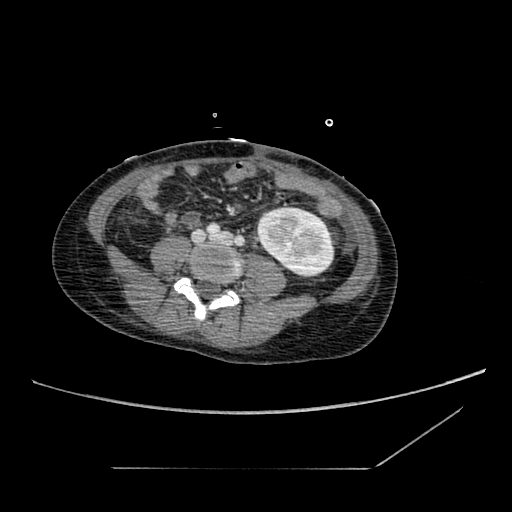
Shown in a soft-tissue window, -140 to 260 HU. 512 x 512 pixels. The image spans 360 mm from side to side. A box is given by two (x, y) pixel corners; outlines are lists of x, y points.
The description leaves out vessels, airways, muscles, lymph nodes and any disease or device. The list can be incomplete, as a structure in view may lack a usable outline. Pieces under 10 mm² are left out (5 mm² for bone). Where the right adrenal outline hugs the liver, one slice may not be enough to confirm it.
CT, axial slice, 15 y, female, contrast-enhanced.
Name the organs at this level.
Small intestine and left kidney.
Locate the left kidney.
Outline (282, 207) (302, 209) (317, 216) (325, 224) (333, 241) (334, 252) (331, 262) (323, 271) (312, 275) (294, 273) (267, 252) (261, 244) (257, 233) (259, 219) (266, 212).
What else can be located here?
Small intestine: outline (167, 166) (173, 166) (173, 173) (162, 179) (157, 187) (155, 199) (159, 205) (165, 210) (172, 209) (176, 211) (176, 218) (172, 224) (169, 224) (159, 216) (152, 213) (143, 204) (138, 194) (138, 186) (141, 181) (150, 174); (182, 210)-(201, 226); (183, 164)-(202, 177); outline (242, 159) (266, 162) (319, 184) (329, 191) (339, 203) (339, 215) (336, 218) (328, 218) (319, 214) (314, 208) (313, 198) (310, 194) (296, 189) (279, 188) (275, 181) (275, 176) (262, 167) (260, 167) (254, 175) (245, 177) (234, 183) (229, 183) (224, 173) (235, 160)
Skeleton: outline (182, 278) (189, 279) (190, 287) (197, 296) (199, 302) (205, 307) (205, 315) (203, 319) (199, 319) (195, 316) (195, 304) (188, 299) (183, 293) (179, 293) (174, 288) (175, 283); outline (229, 291) (234, 292) (238, 297) (239, 301) (236, 304) (232, 306) (221, 306) (215, 309) (209, 308) (210, 304) (215, 299) (220, 298) (223, 295) (226, 295)
Outer skin contour: outline (230, 138) (310, 158) (351, 183) (379, 210) (395, 247) (395, 294) (382, 328) (355, 353) (335, 359) (277, 365) (221, 361) (192, 351) (142, 341) (110, 329) (76, 306) (61, 288) (52, 263) (54, 236) (68, 207) (90, 183) (133, 156) (187, 142)